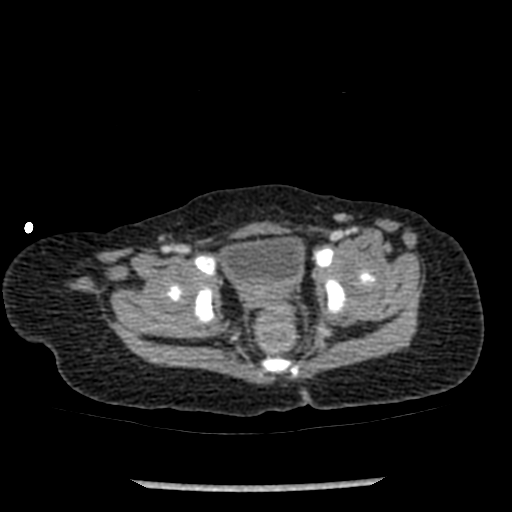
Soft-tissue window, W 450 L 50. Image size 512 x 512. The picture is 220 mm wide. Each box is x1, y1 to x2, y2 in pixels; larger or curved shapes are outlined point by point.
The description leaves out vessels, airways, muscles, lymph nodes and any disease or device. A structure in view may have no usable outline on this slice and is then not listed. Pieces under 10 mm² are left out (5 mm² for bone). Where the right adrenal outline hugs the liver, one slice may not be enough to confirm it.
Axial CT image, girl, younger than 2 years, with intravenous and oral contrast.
On this slice:
The bladder is at outline [289, 235, 299, 236, 303, 246, 303, 274, 298, 283, 265, 285, 247, 289, 236, 288, 230, 283, 218, 258, 218, 251, 222, 246]. Rectum: outline [273, 302, 283, 302, 294, 308, 293, 326, 297, 338, 294, 345, 289, 350, 281, 353, 268, 354, 264, 352, 258, 344, 255, 334, 255, 325, 261, 310, 266, 305]. Uterus with cervix: outline [268, 286, 289, 287, 290, 294, 284, 300, 270, 301, 261, 307, 250, 309, 245, 307, 240, 302, 236, 293, 237, 291, 253, 290]. Head of the right femur at x1=166 y1=283 x2=183 y2=303. Head of the left femur: x1=359 y1=268 x2=377 y2=284. Remaining bones: x1=195 y1=256 x2=214 y2=274; x1=195 y1=288 x2=213 y2=321; x1=263 y1=359 x2=289 y2=371; x1=316 y1=248 x2=333 y2=266; x1=326 y1=279 x2=345 y2=311. Body surface (skin): outline [270, 184, 399, 206, 419, 214, 451, 236, 471, 265, 483, 312, 483, 342, 469, 374, 454, 387, 429, 397, 344, 409, 303, 408, 234, 417, 121, 407, 91, 399, 70, 386, 51, 356, 14, 329, 1, 304, 1, 273, 18, 252, 37, 237, 114, 228, 160, 214, 209, 192].